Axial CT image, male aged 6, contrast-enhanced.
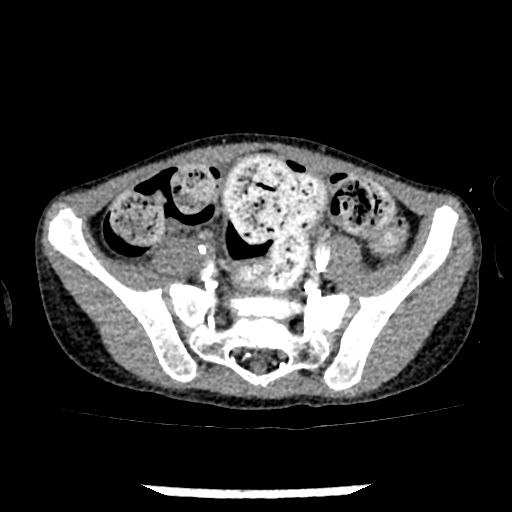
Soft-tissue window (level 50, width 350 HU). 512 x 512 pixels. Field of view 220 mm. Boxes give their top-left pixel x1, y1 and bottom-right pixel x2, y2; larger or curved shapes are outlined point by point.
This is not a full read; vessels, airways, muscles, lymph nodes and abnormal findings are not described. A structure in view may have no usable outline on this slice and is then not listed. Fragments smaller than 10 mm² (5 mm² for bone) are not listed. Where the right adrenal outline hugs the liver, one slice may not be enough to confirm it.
Outlined structures:
Large intestine: outline [258, 152, 294, 158, 324, 179, 334, 171, 345, 171, 380, 185, 390, 195, 408, 226, 408, 236, 402, 249, 389, 257, 376, 255, 367, 242, 325, 217, 310, 232, 290, 230, 282, 233, 263, 258, 234, 265, 223, 249, 220, 207, 209, 222, 172, 233, 140, 258, 122, 257, 105, 244, 101, 221, 106, 208, 118, 194, 142, 178, 164, 166, 182, 162, 212, 163, 225, 168, 242, 156]
Rectum: outline [289, 232, 301, 232, 309, 242, 307, 262, 301, 275, 293, 285, 282, 291, 264, 291, 242, 289, 232, 282, 230, 275, 236, 267, 263, 261, 269, 255, 275, 243]
Bones: outline [66, 208, 81, 220, 81, 232, 88, 249, 113, 278, 137, 292, 161, 289, 161, 298, 178, 337, 195, 363, 195, 375, 190, 380, 180, 381, 167, 373, 143, 326, 112, 289, 50, 242, 50, 222, 60, 210]; outline [172, 284, 197, 288, 205, 302, 202, 324, 217, 334, 231, 329, 243, 317, 232, 305, 234, 299, 271, 297, 298, 304, 296, 311, 282, 318, 267, 317, 299, 339, 306, 339, 313, 333, 314, 318, 324, 297, 345, 294, 349, 303, 339, 325, 331, 331, 324, 329, 321, 332, 329, 344, 329, 351, 320, 364, 299, 367, 264, 386, 250, 382, 225, 364, 203, 358, 193, 349, 189, 340, 195, 328, 177, 315, 169, 292] with a hole [244, 345, 281, 349, 289, 356, 288, 362, 268, 374, 256, 376, 229, 358, 232, 348]; outline [445, 205, 457, 214, 457, 219, 444, 260, 409, 292, 389, 316, 374, 338, 359, 380, 343, 389, 330, 387, 324, 375, 338, 354, 345, 330, 361, 307, 359, 299, 381, 295, 402, 279, 427, 241, 435, 211]
Skin surface: outline [237, 132, 276, 134, 318, 142, 412, 180, 447, 190, 467, 205, 481, 238, 477, 306, 461, 348, 434, 377, 406, 391, 365, 403, 251, 411, 192, 403, 122, 387, 93, 375, 68, 356, 54, 336, 44, 312, 36, 273, 36, 232, 46, 207, 69, 188, 185, 142]